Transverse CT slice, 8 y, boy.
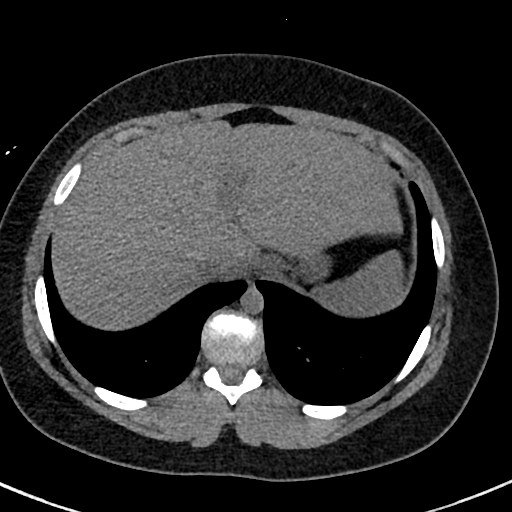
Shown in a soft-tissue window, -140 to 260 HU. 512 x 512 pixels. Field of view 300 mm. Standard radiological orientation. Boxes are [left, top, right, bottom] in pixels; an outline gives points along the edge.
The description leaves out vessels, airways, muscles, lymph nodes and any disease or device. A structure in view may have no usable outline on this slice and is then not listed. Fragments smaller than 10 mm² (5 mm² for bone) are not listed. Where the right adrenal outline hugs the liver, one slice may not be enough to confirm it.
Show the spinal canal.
At [219, 363, 245, 384].
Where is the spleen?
Outline 390,249 399,251 404,279 403,295 392,307 371,315 352,316 330,309 313,296 311,291 314,286 330,284 351,276 369,259.
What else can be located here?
Right lung: outline 47,256 53,285 65,311 76,322 102,332 139,328 209,284 242,280 245,290 205,318 195,360 176,385 156,395 134,397 92,382 64,352 54,332 48,306 44,280
Left lung: outline 412,184 421,193 429,215 435,261 435,291 427,322 399,370 370,395 332,405 309,403 295,397 280,382 268,360 264,296 257,282 264,280 280,284 344,320 369,320 393,312 410,295 418,271 418,214 410,188
Esophagus: [253, 253, 287, 273]
Liver: outline 216,121 225,122 232,128 256,123 303,126 331,132 364,146 379,156 391,171 403,230 349,237 303,255 262,250 251,259 248,275 203,281 156,315 129,327 105,329 79,320 62,299 52,260 56,222 73,190 100,160 130,142 174,128
Stomach: [293, 252, 331, 283]
Skeleton: outline 40,278 42,279 45,288 45,296 47,301 47,308 49,312 53,340 51,340 46,335 40,323 35,305 36,283; outline 76,165 79,165 79,175 73,187 62,202 57,204 55,203 54,197 58,186 67,173; outline 96,388 102,388 122,396 142,400 145,402 145,405 132,410 126,410 113,406 104,401 96,393; outline 212,367 217,371 221,382 226,386 238,386 243,381 247,372 251,369 254,370 260,377 261,383 257,387 243,393 233,404 231,404 221,392 210,387 204,381 204,374; [209, 314, 255, 341]; [303, 405, 345, 419]; outline 428,326 430,329 430,335 424,352 409,372 401,379 397,380 420,335 423,330; [432, 219, 444, 266]
Outer skin contour: outline 236,52 306,58 396,91 415,105 441,133 477,200 491,242 498,278 499,304 493,344 475,389 458,418 434,443 411,457 368,471 305,481 141,471 85,455 44,435 25,418 1,385 0,219 1,212 32,162 75,114 117,83 168,62